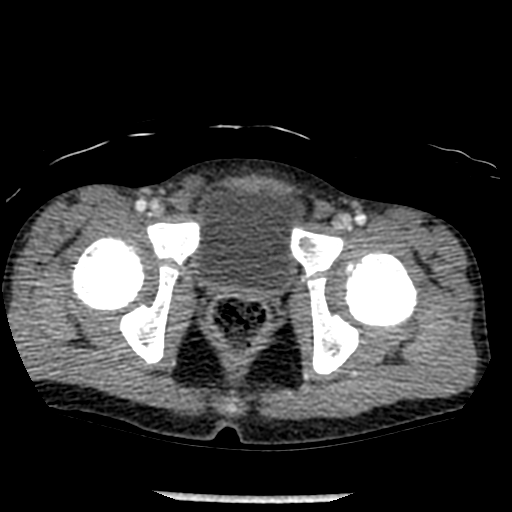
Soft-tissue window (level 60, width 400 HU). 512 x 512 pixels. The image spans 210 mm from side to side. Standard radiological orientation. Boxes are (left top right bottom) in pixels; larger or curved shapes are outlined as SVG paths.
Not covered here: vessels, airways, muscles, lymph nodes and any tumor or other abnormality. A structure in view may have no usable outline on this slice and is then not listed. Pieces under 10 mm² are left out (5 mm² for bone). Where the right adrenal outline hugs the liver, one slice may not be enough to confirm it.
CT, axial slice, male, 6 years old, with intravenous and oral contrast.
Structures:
| Structure | Location |
|---|---|
| Right proximal femur | outline M105 238H118L129 242L136 248L142 259L141 285L134 297L122 307L107 309L92 307L79 299L72 286L74 269L81 256L93 243Z; 6.8 cm² |
| Urinary bladder | outline M254 188L289 192L297 195L303 203V214L290 229L288 238L295 267L293 279L279 293L210 291L196 280L192 267L201 237L200 201L215 191Z; 16.5 cm² |
| Rectum | outline M226 293H241L263 298L270 303L274 311L271 327L248 360L239 367H233L228 363L206 320L210 301L215 296Z; 6.1 cm² |
| Left proximal femur | outline M372 253H387L395 257L415 290L413 308L399 322L388 325L364 323L359 321L349 309L346 297V268L357 258Z; 7.0 cm² |
| Other bones | outline M164 265L175 269L178 273L172 287L165 322L163 354L158 361L148 363L134 351L119 326L122 317L126 314L141 305L150 307L153 304L158 292L159 270Z; (147 222 199 264); (291 228 343 277); outline M321 277L325 278L323 294L329 313L332 316H339L358 331V343L355 349L341 365L328 374L318 373L313 368L312 363L314 336L308 281Z |
| Skin surface | outline M220 158H257L289 164L356 196L425 211L448 223L463 237L475 257L483 285L488 356L479 379L460 405L442 415L364 435L308 444L261 446L230 436L187 440L159 435L101 417L62 411L45 399L21 357L1 306L4 302L1 264L23 224L41 205L67 190L90 184H148L199 162Z |